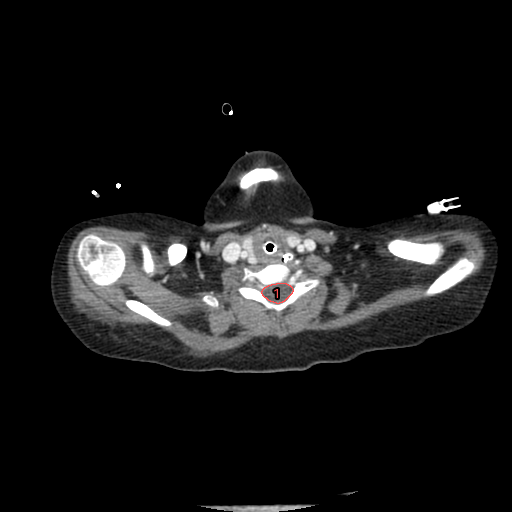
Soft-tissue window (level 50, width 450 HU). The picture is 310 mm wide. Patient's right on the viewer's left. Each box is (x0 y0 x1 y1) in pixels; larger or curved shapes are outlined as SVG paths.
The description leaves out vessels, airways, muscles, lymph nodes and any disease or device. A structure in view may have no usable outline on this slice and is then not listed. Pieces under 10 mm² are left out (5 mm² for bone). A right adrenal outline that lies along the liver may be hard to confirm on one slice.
CT, axial slice, female, 8 years old, with intravenous contrast.
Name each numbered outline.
1: spinal canal
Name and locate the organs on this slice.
Spinal canal at (261 283 293 303). Bones at (76 235 125 285); outline M128 300H135L146 305L159 316L166 319L170 324L162 325L133 311L126 304Z; (143 246 153 272); (168 244 186 265); (204 296 217 305); outline M307 280H316L317 284L280 310H277L273 307H267L260 301L248 299L244 297L239 291V289L243 287H250L256 289L269 303L277 305L283 303L289 297L295 285L298 282H304Z; outline M256 168H269L277 174V177L275 179L262 180L252 184L247 188H243L240 185L241 179L248 172Z; (244 264 288 284); (290 271 300 284); (388 240 440 263); outline M463 259H466L473 264V268L467 274L454 284L441 291L435 293L427 292L430 286L441 275Z. Skin surface at outline M254 151H267L280 157L305 191L315 212L329 222L348 226L369 225L414 214L438 204H447L479 219L492 232L498 249L495 275L480 312L460 329L415 345L372 351L342 362L269 373L187 371L109 357L81 342L58 313L52 298V265L64 235L86 220L129 212L195 220L234 163Z.